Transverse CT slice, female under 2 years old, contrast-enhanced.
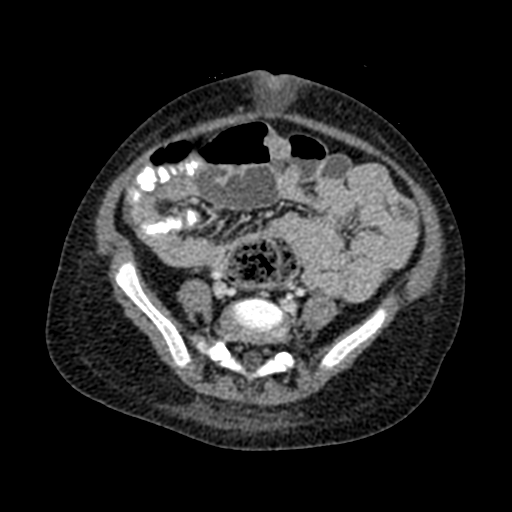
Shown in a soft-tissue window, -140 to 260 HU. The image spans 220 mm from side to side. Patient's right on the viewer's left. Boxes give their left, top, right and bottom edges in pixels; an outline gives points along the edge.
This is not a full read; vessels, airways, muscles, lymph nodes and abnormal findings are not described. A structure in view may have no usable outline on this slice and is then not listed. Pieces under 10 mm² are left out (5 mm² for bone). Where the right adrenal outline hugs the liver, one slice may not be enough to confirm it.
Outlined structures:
| Structure | Location |
|---|---|
| Small intestine | outline (257, 117) (284, 137) (294, 131) (316, 137) (327, 147) (330, 155) (347, 155) (352, 168) (367, 163) (385, 166) (395, 189) (417, 207) (418, 235) (411, 254) (404, 266) (390, 275) (368, 298) (359, 302) (345, 301) (304, 284) (299, 278) (302, 261) (291, 237) (285, 232) (267, 231) (270, 219) (290, 211) (304, 218) (325, 214) (302, 199) (279, 198) (269, 205) (245, 208) (223, 206) (199, 194) (156, 200) (153, 209) (161, 217) (176, 217) (186, 209) (198, 213) (199, 222) (178, 228) (175, 234) (180, 238) (201, 239) (222, 246) (224, 258) (214, 266) (168, 265) (124, 217) (126, 190) (138, 167) (145, 164) (158, 170) (179, 166) (194, 157) (199, 142) (210, 133) |
| Large intestine | outline (181, 138) (188, 138) (193, 141) (194, 144) (192, 151) (185, 160) (178, 164) (165, 165) (161, 167) (153, 167) (148, 163) (146, 157) (149, 153) (163, 144); outline (259, 234) (282, 235) (290, 241) (299, 264) (295, 278) (274, 289) (230, 284) (225, 279) (223, 272) (231, 249) (239, 240) |
| Bones | outline (128, 263) (132, 265) (141, 290) (149, 302) (174, 326) (180, 336) (189, 358) (184, 365) (179, 365) (175, 361) (161, 331) (152, 319) (135, 303) (116, 281) (116, 276) (120, 268) (124, 264); left=208, top=342, right=241, bottom=370; outline (255, 299) (263, 300) (279, 309) (282, 313) (281, 319) (268, 329) (250, 327) (241, 322) (236, 314) (235, 306) (246, 300); left=257, top=352, right=293, bottom=375; outline (379, 310) (383, 310) (385, 315) (381, 324) (374, 332) (351, 349) (337, 363) (331, 366) (323, 364) (323, 360) (326, 355) (339, 342) (360, 328) (371, 319) |
| Skin surface | outline (250, 71) (278, 72) (319, 82) (355, 98) (385, 118) (411, 143) (432, 171) (459, 229) (464, 253) (465, 291) (453, 342) (420, 404) (399, 422) (368, 437) (291, 450) (248, 451) (217, 447) (121, 413) (87, 397) (61, 375) (47, 348) (47, 307) (62, 246) (84, 194) (103, 165) (142, 122) (171, 100) (209, 82) |